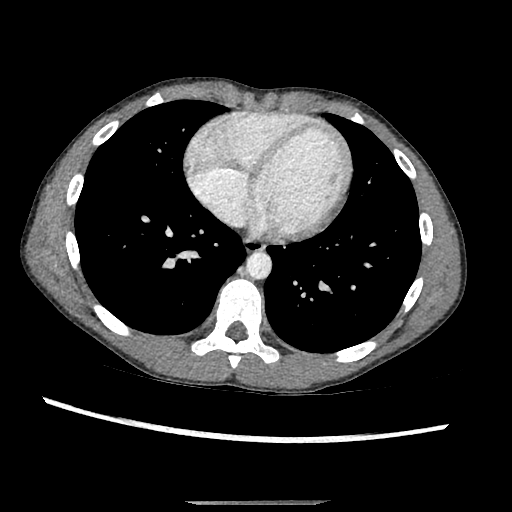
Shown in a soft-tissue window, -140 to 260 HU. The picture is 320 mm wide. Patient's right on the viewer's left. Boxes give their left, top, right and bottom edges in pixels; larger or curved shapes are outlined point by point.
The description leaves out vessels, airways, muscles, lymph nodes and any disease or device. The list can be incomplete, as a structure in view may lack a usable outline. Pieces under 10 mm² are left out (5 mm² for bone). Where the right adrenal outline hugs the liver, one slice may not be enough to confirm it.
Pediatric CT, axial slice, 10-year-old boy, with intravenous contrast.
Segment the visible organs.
The right lung is at outline (177, 100) (200, 100) (224, 108) (193, 132) (183, 150) (181, 171) (193, 197) (239, 237) (245, 256) (219, 286) (209, 312) (200, 323) (180, 333) (151, 333) (119, 319) (94, 294) (82, 270) (74, 220) (86, 171) (94, 153) (143, 110) with a hole (143, 213) (151, 220) (148, 224) (139, 218) with a hole (166, 224) (174, 232) (172, 238) (163, 232) with a hole (183, 249) (196, 249) (202, 258) (190, 264) (179, 260) (172, 270) (160, 267) (168, 255). Heart: outline (235, 109) (315, 114) (327, 120) (342, 135) (352, 160) (351, 183) (341, 209) (320, 232) (284, 244) (245, 240) (192, 193) (183, 172) (183, 155) (189, 141) (206, 121). Spinal canal at left=227, top=322, right=246, bottom=339. The esophagus is at left=244, top=242, right=266, bottom=252. Left lung at outline (329, 114) (366, 128) (391, 153) (409, 179) (417, 203) (421, 253) (411, 284) (395, 314) (382, 329) (336, 351) (307, 351) (285, 341) (274, 330) (266, 314) (264, 285) (274, 267) (267, 249) (270, 246) (285, 249) (317, 236) (336, 219) (348, 200) (354, 177) (352, 152) (341, 131) (327, 119) with a hole (363, 261) (368, 261) (373, 267) (367, 270) (361, 264) with a hole (319, 279) (334, 292) (321, 292) (317, 288). Bones at left=65, top=232, right=79, bottom=267; left=66, top=174, right=83, bottom=204; outline (113, 121) (116, 121) (118, 123) (113, 133) (103, 142) (99, 144) (94, 144) (92, 141) (94, 136) (106, 124); outline (96, 305) (101, 306) (119, 320) (127, 328) (128, 333) (126, 335) (122, 335) (112, 331) (107, 327) (97, 315) (94, 309) (94, 306); left=146, top=93, right=162, bottom=105; outline (237, 279) (251, 283) (259, 293) (261, 319) (258, 333) (262, 343) (277, 352) (279, 357) (274, 362) (266, 363) (253, 352) (243, 353) (213, 349) (198, 355) (192, 350) (194, 343) (206, 338) (213, 331) (217, 321) (216, 312) (220, 303) (220, 294) (230, 282) with a hole (237, 319) (247, 328) (248, 338) (236, 344) (224, 333) (227, 327); left=228, top=355, right=240, bottom=367; outline (370, 341) (373, 342) (375, 346) (370, 352) (363, 357) (350, 362) (342, 362) (337, 360) (337, 353) (341, 350); left=352, top=113, right=363, bottom=122; outline (395, 149) (399, 150) (404, 154) (411, 162) (415, 170) (414, 177) (410, 177) (398, 164) (394, 154); outline (419, 278) (422, 279) (421, 291) (413, 305) (406, 311) (404, 299) (412, 284); left=419, top=213, right=433, bottom=244. Skin surface at outline (190, 76) (225, 78) (258, 88) (330, 90) (359, 100) (384, 118) (429, 167) (457, 218) (465, 248) (466, 280) (462, 296) (451, 314) (421, 341) (358, 377) (303, 395) (254, 392) (227, 386) (195, 387) (161, 381) (131, 366) (66, 317) (30, 279) (20, 253) (26, 221) (44, 176) (66, 147) (101, 113) (148, 86).